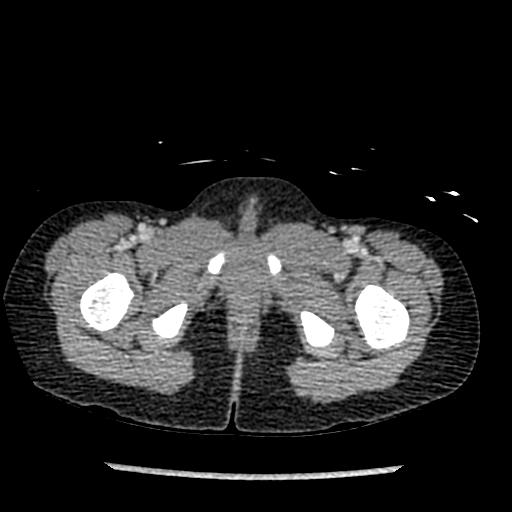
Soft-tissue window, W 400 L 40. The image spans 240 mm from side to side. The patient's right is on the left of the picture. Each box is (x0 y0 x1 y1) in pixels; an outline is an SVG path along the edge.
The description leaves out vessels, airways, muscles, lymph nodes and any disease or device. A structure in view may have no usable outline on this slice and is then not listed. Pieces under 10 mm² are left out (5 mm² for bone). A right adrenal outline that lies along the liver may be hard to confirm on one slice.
Axial CT image, 3 y, girl, with intravenous and oral contrast.
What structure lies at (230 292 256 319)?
Rectum.
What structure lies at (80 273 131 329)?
Right proximal femur.
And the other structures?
Left proximal femur: (355 284 408 348)
Other bones: (153 303 187 337); (208 253 224 273); (268 255 280 274); (301 311 333 346)
Skin surface: outline M246 175L285 180L320 209L334 216L394 220L427 230L446 242L467 272L479 316L477 355L461 385L430 405L391 419L351 423L295 437H261L236 431L183 433L155 429L104 409L66 403L44 392L24 363L2 299L14 262L36 228L56 212L83 202L126 200L166 208L178 207L215 182Z